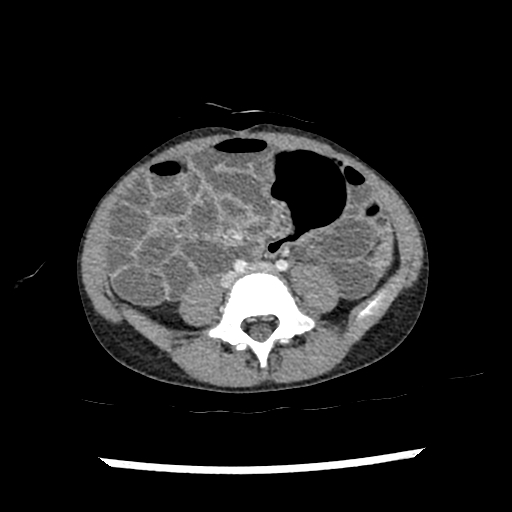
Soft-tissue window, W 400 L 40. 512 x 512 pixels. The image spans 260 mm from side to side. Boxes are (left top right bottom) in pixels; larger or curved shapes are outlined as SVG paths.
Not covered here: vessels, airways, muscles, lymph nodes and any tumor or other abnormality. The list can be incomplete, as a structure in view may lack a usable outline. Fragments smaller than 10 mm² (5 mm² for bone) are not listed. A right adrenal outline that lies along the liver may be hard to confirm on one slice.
Pediatric CT, axial slice, female, 5 years old, with intravenous contrast.
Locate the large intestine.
Outline M286 149H308L334 160L345 178L346 204L336 222L317 229L303 242L285 245L276 254L270 255L266 245L276 240L283 228L282 211L272 200L270 192L273 171L271 162L276 153Z; outline M372 197H376L380 200L385 211L391 229L394 248L393 259L387 270L380 276L375 272L372 266V258L376 250L379 236L373 224L363 214L364 205Z.
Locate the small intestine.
Outline M236 137L269 140L279 146L270 157L268 191L270 202L280 213L279 234L265 242L260 259L246 261L235 258V266L231 270L195 277L185 287L179 302L167 300L156 306H140L122 299L110 285L106 264L107 220L122 189L151 164Z; outline M336 157L359 170L375 191L374 195L363 202L361 216L371 224L376 236L370 266L377 278V285L354 300L341 296L338 282L326 265L294 264L290 261L292 250L318 231L334 226L346 211L349 185Z.
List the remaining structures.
- Bones: outline M252 273H266L276 278L289 293L297 309L313 322L312 327L301 333H295L286 341L275 339L264 366L248 344L243 349H237L236 344L209 334L221 322L235 283Z with a hole M270 313L276 315L280 322L264 342L253 340L241 330L240 323L245 317Z; (360 300 376 315)
- Skin surface: outline M262 124L300 128L332 142L385 178L405 199L421 227L428 262L425 297L414 325L393 350L377 361L326 381L293 389L223 393L166 383L129 369L99 342L80 296L78 249L94 208L124 174L168 140L199 128L238 132Z